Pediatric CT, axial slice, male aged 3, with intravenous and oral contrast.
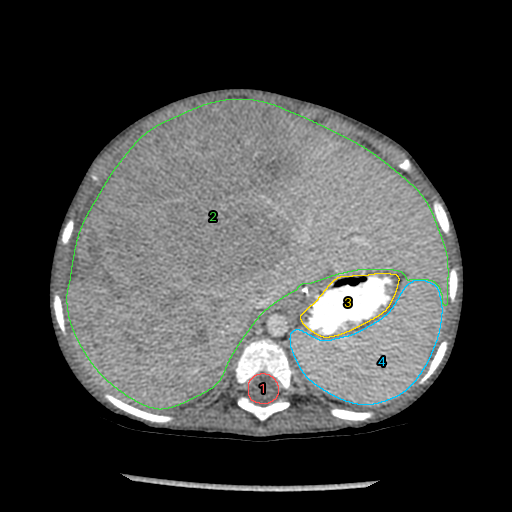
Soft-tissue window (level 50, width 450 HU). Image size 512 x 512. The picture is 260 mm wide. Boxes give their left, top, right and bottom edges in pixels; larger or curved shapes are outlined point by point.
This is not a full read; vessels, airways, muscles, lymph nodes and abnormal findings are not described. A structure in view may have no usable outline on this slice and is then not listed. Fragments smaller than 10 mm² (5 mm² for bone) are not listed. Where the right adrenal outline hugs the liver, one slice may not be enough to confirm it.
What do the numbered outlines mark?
1: spinal canal
2: liver
3: stomach
4: spleen
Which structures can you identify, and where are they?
- Liver: outline (225, 99) (263, 101) (312, 120) (363, 146) (412, 184) (427, 202) (445, 247) (447, 304) (442, 303) (440, 289) (433, 281) (407, 280) (400, 271) (392, 269) (358, 269) (303, 283) (258, 317) (212, 388) (172, 407) (148, 407) (108, 382) (90, 362) (74, 334) (68, 317) (66, 294) (76, 240) (108, 177) (142, 135) (188, 110)
- Spinal canal: left=248, top=373, right=278, bottom=403
- Spleen: outline (413, 280) (425, 280) (437, 287) (442, 313) (431, 355) (405, 391) (378, 403) (357, 404) (328, 393) (305, 376) (290, 347) (289, 338) (293, 330) (302, 330) (320, 340) (353, 334) (385, 315) (404, 287)
- Stomach: outline (374, 273) (396, 274) (399, 278) (395, 294) (389, 306) (381, 314) (349, 331) (329, 337) (314, 333) (302, 323) (300, 315) (334, 279) (340, 276)
- Left adrenal gland: outline (308, 387) (316, 389) (322, 394) (321, 398) (326, 403) (332, 405) (328, 405) (318, 399) (308, 389)
- Skeleton: left=54, top=296, right=64, bottom=330; left=62, top=221, right=73, bottom=242; outline (109, 395) (126, 403) (129, 406) (158, 416) (166, 416) (169, 419) (167, 421) (158, 422) (134, 415) (116, 406) (107, 397); outline (262, 340) (268, 344) (272, 343) (278, 349) (282, 350) (291, 371) (289, 375) (289, 385) (287, 387) (285, 387) (274, 375) (268, 371) (265, 366) (245, 381) (240, 382) (238, 380) (236, 368) (244, 353) (244, 350) (253, 342) (259, 342); outline (242, 398) (247, 399) (255, 406) (264, 408) (279, 402) (287, 402) (289, 404) (286, 408) (279, 411) (275, 411) (264, 419) (260, 419) (253, 412) (244, 409) (238, 404) (238, 401); left=333, top=409, right=369, bottom=420; left=400, top=161, right=407, bottom=167; outline (443, 342) (446, 343) (446, 347) (441, 360) (433, 372) (421, 382) (422, 378) (428, 372) (438, 348); left=434, top=204, right=448, bottom=231; left=449, top=270, right=457, bottom=299
- Outer skin contour: outline (235, 88) (263, 90) (318, 104) (381, 132) (415, 160) (450, 214) (459, 244) (463, 277) (460, 317) (453, 346) (442, 370) (425, 392) (387, 419) (350, 429) (262, 437) (162, 429) (126, 418) (103, 406) (76, 378) (62, 354) (50, 313) (51, 266) (62, 222) (88, 168) (116, 135) (154, 110) (195, 94)